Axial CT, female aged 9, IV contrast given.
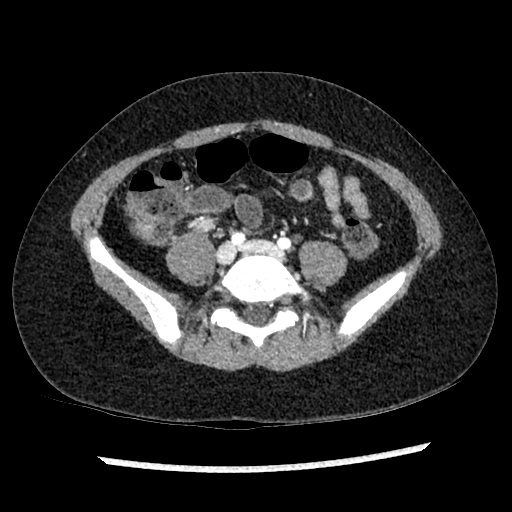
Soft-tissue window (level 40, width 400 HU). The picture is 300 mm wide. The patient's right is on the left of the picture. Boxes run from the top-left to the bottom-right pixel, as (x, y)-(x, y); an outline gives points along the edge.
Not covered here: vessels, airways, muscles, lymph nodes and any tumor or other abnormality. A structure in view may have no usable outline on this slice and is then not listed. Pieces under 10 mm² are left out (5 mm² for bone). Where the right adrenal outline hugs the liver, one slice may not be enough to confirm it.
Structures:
The small intestine is at outline (198, 186) (218, 187) (232, 196) (252, 194) (266, 188) (272, 192) (261, 198) (262, 221) (258, 227) (251, 229) (240, 221) (232, 206) (219, 211) (190, 212) (187, 208) (188, 194); (287, 179)-(314, 202); outline (324, 166) (331, 166) (335, 168) (338, 174) (338, 210) (343, 216) (339, 227) (335, 226) (332, 222) (332, 214) (328, 210) (324, 202) (323, 188) (317, 179) (318, 172); (342, 175)-(370, 219); 14.6 cm². Large intestine: outline (169, 160) (177, 162) (183, 172) (185, 215) (173, 225) (167, 241) (159, 244) (146, 243) (137, 239) (130, 228) (126, 210) (128, 182) (136, 171) (150, 168) (155, 172); outline (264, 132) (304, 142) (314, 159) (313, 169) (308, 173) (275, 174) (264, 171) (248, 161) (239, 171) (221, 183) (207, 183) (196, 174) (193, 151) (197, 145) (228, 136) (238, 138) (247, 144) (252, 138); (341, 216)-(378, 258); 32.5 cm². Bones: outline (96, 237) (114, 261) (129, 276) (160, 295) (174, 308) (177, 317) (177, 327) (180, 332) (180, 335) (175, 341) (169, 342) (158, 335) (147, 308) (136, 293) (122, 278) (91, 256) (90, 240); outline (220, 308) (227, 308) (232, 311) (237, 319) (241, 322) (259, 328) (265, 327) (274, 322) (278, 312) (280, 311) (292, 311) (297, 316) (297, 319) (293, 325) (268, 334) (263, 339) (261, 345) (257, 346) (254, 344) (249, 336) (236, 332) (228, 327) (212, 323) (212, 314); outline (246, 255) (271, 256) (278, 260) (294, 279) (301, 291) (285, 292) (268, 301) (246, 301) (235, 296) (222, 281) (230, 269); outline (400, 272) (404, 272) (405, 276) (403, 283) (397, 291) (376, 310) (361, 327) (349, 335) (341, 333) (339, 331) (348, 311) (369, 293) (374, 291). Skin surface: outline (223, 72) (286, 72) (318, 78) (351, 90) (392, 117) (431, 155) (462, 193) (491, 250) (497, 300) (493, 323) (480, 353) (455, 383) (414, 403) (352, 419) (296, 425) (246, 422) (181, 425) (136, 419) (83, 405) (54, 388) (35, 366) (16, 324) (12, 281) (22, 237) (43, 193) (71, 157) (123, 109) (168, 84).